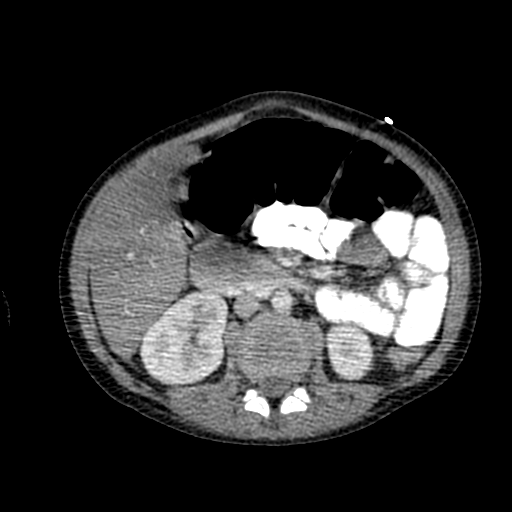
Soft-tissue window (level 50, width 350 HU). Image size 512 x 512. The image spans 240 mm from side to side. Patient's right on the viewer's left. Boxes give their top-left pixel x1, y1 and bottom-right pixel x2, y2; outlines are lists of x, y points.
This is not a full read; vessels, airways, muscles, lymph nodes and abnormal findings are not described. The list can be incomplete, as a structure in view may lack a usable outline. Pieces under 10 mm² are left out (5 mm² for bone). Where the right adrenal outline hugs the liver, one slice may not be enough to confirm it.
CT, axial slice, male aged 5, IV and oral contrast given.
On this slice:
Liver: outline [184, 142, 196, 147, 197, 156, 185, 175, 172, 172, 165, 177, 164, 191, 189, 243, 186, 288, 156, 319, 134, 354, 126, 360, 106, 341, 94, 309, 89, 275, 94, 231, 111, 195, 139, 166, 162, 150]
Gallbladder: outline [172, 174, 182, 176, 187, 183, 188, 194, 183, 201, 173, 201, 166, 192, 165, 182, 166, 179]
Duodenum: outline [214, 239, 244, 246, 310, 282, 314, 289, 306, 292, 278, 287, 265, 299, 260, 299, 245, 295, 226, 296, 196, 287, 189, 274, 190, 255, 198, 245]
Small bowel: outline [274, 202, 324, 208, 340, 217, 362, 222, 371, 222, 390, 210, 435, 218, 443, 228, 449, 264, 447, 297, 435, 336, 423, 344, 405, 345, 379, 339, 359, 327, 326, 319, 315, 303, 315, 291, 319, 286, 344, 285, 364, 292, 381, 270, 338, 265, 313, 257, 301, 249, 268, 250, 254, 245, 250, 240, 250, 228, 259, 211]
Large bowel: outline [268, 117, 318, 120, 379, 144, 421, 176, 437, 204, 439, 215, 413, 213, 393, 206, 373, 221, 364, 221, 343, 217, 327, 205, 276, 200, 260, 205, 247, 227, 237, 235, 190, 239, 179, 209, 188, 199, 190, 174, 198, 158, 225, 134, 248, 122]; outline [390, 346, 397, 346, 407, 350, 422, 348, 424, 350, 424, 354, 421, 360, 414, 368, 409, 371, 402, 372, 394, 367, 387, 358, 386, 351]
Right kidney: outline [200, 291, 219, 295, 227, 306, 221, 360, 212, 372, 199, 381, 159, 381, 148, 372, 140, 357, 144, 340, 169, 308, 187, 295]
Left kidney: outline [339, 325, 349, 325, 359, 329, 371, 343, 373, 359, 367, 372, 360, 377, 345, 377, 340, 375, 332, 365, 328, 351, 328, 336, 330, 332]
Bone: x1=244 y1=390 x2=269 y2=416; outline [298, 388, 303, 389, 308, 397, 309, 400, 304, 402, 306, 408, 304, 410, 283, 413, 281, 411, 281, 406, 284, 400, 289, 396, 293, 396, 294, 392]
Body surface (skin): outline [264, 91, 291, 91, 330, 100, 386, 120, 416, 140, 437, 159, 459, 189, 473, 221, 481, 263, 480, 301, 473, 334, 459, 365, 444, 382, 362, 429, 332, 439, 295, 445, 243, 445, 203, 439, 168, 427, 120, 403, 96, 383, 79, 359, 64, 324, 58, 289, 61, 249, 72, 215, 88, 188, 115, 159, 171, 124, 235, 98]